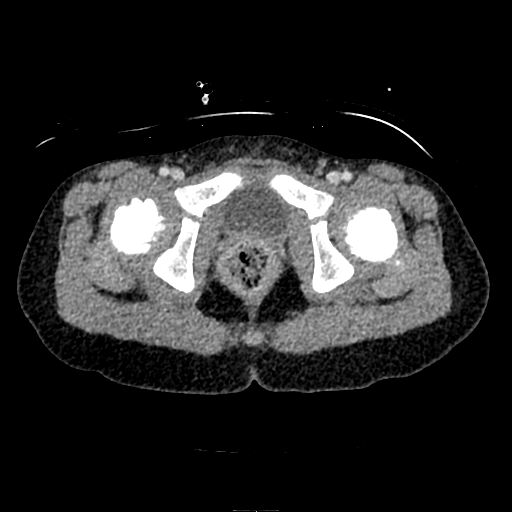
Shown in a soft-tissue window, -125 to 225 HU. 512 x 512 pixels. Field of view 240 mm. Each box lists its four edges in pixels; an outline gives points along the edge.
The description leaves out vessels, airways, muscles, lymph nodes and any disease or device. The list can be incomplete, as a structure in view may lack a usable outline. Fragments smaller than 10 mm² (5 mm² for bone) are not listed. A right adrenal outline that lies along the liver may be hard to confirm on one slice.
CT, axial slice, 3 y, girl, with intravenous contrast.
Structures:
[{"structure": "urinary bladder", "location": ["outline (249, 181) (261, 182) (270, 186) (284, 200) (289, 215) (289, 227) (281, 238) (270, 239) (248, 234) (231, 234) (220, 227) (219, 213) (222, 204) (233, 190)"]},
{"structure": "rectum", "location": ["outline (245, 240) (262, 242) (276, 254) (279, 261) (277, 274) (255, 304) (245, 301) (232, 291) (222, 281) (216, 268) (220, 256) (226, 249)"]},
{"structure": "uterus and cervix", "location": ["left=230, top=236, right=255, bottom=242"]},
{"structure": "right femoral head", "location": ["left=111, top=198, right=164, bottom=253"]},
{"structure": "left femoral head", "location": ["left=346, top=207, right=396, bottom=261"]},
{"structure": "other bones", "location": ["outline (186, 218) (196, 222) (198, 229) (191, 263) (193, 287) (189, 291) (182, 291) (157, 275) (154, 271) (154, 265) (158, 258) (175, 244) (180, 233) (182, 222)", "outline (224, 173) (237, 175) (240, 179) (238, 185) (221, 200) (209, 205) (200, 215) (190, 213) (180, 204) (176, 197) (177, 190) (205, 182)", "outline (279, 175) (289, 176) (306, 186) (329, 195) (331, 197) (331, 202) (325, 212) (320, 216) (311, 218) (304, 209) (289, 203) (272, 185) (273, 179)", "outline (322, 220) (326, 223) (329, 241) (353, 268) (353, 272) (348, 279) (327, 291) (317, 291) (312, 285) (314, 273) (314, 250) (311, 227)"]},
{"structure": "skin surface", "location": ["outline (236, 134) (285, 136) (339, 156) (396, 162) (434, 180) (453, 202) (487, 271) (487, 302) (473, 330) (445, 356) (420, 371) (339, 391) (295, 392) (260, 387) (223, 394) (156, 391) (118, 383) (73, 367) (55, 356) (36, 334) (22, 310) (17, 277) (30, 234) (57, 187) (72, 174) (98, 162) (174, 151) (215, 137)"]}]